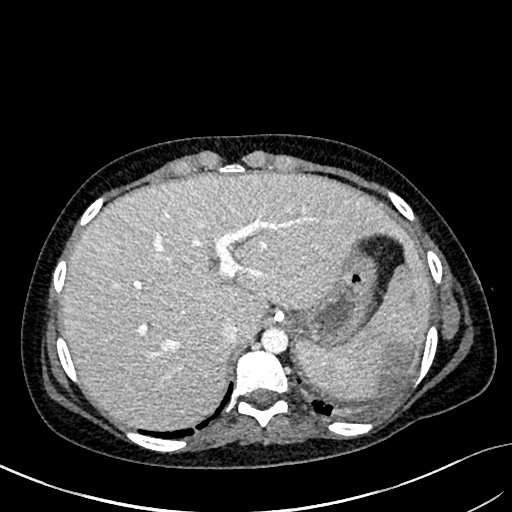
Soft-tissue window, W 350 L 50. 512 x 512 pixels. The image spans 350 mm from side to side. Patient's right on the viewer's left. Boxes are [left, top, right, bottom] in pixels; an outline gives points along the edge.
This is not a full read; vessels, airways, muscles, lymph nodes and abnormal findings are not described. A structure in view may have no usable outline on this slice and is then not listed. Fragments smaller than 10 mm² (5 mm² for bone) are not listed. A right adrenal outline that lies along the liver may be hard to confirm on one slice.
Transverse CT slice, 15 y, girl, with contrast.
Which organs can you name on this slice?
Liver, vertebral canal, esophagus, spleen and stomach.
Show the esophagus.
At [261, 306, 294, 331]; area 3.0 cm².
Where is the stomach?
Outline 359,244 370,253 378,268 378,284 373,306 357,331 342,344 330,346 317,343 298,327 295,314 314,310 327,299; area 20.1 cm².
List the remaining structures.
- Liver: outline 246,172 289,172 328,178 368,195 395,216 417,249 430,282 430,315 420,351 416,357 417,304 403,246 391,237 370,236 357,242 338,281 317,306 300,310 274,303 267,305 257,333 235,352 225,391 208,416 180,429 155,430 129,425 104,409 87,392 64,339 60,304 74,247 96,215 120,196 181,177; area 262.6 cm²
- Vertebral canal: [247, 388, 275, 406]
- Spleen: outline 400,264 404,264 409,273 416,316 415,344 403,380 393,392 370,399 343,399 322,391 300,369 293,353 295,338 329,348 346,343 379,309 388,292 392,274; area 39.3 cm²
- Bone: [53, 262, 66, 291]; outline 59,339 62,339 65,343 75,372 75,380 72,379 66,373 60,361 57,349 57,342; outline 99,199 101,200 101,205 97,213 89,221 82,224 80,222 86,210; outline 132,433 162,440 184,442 185,444 182,447 174,450 160,451 136,443 128,436; [220, 166, 243, 171]; outline 255,351 270,354 277,359 283,370 287,384 286,389 284,391 277,391 266,387 255,387 250,391 237,395 233,399 233,404 228,409 232,402 232,395 237,386 238,362 244,355; outline 279,401 283,401 286,403 287,410 284,412 275,413 263,426 254,416 241,413 238,410 238,406 241,402 244,402 257,410 264,411 269,409; [329, 422, 370, 435]; outline 390,193 396,195 407,204 412,212 412,219 406,217 395,206 389,195; outline 431,328 435,329 437,336 435,352 427,371 418,381 422,367 422,359 424,356 426,339 428,332; [427, 252, 442, 281]
- Body surface (skin): outline 248,134 299,134 349,144 383,160 418,189 459,241 483,287 496,348 495,369 490,382 472,399 417,421 374,445 346,455 294,465 281,464 260,469 156,467 107,457 64,439 48,426 36,409 24,377 20,353 20,332 28,288 42,246 60,213 86,180 125,154 182,138